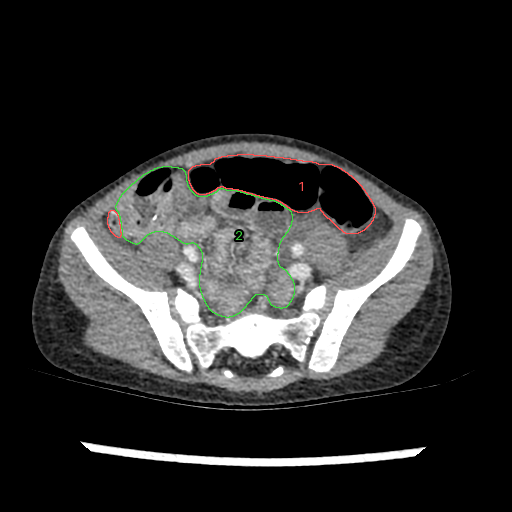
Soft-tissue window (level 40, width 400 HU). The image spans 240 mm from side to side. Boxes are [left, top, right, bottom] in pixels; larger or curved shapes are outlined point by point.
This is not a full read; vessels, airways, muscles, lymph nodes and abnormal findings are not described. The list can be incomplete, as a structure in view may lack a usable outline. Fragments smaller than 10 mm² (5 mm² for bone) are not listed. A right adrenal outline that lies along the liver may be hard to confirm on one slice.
CT, axial slice, 6 y, girl, contrast-enhanced.
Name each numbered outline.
1: large intestine
2: small intestine
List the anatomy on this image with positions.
Small intestine: outline 162,166 182,168 189,188 198,196 206,196 220,188 236,190 274,200 291,211 291,225 279,244 277,254 279,265 294,283 294,294 286,307 275,307 265,295 256,294 239,313 229,317 218,315 208,308 200,291 202,253 196,244 183,243 162,231 148,234 137,244 122,236 120,217 115,208 119,197 143,174
Large intestine: [107, 210, 121, 237]; outline 237,154 283,157 337,166 351,175 367,193 375,207 373,220 358,233 345,233 319,208 297,212 275,199 222,186 206,194 198,194 192,189 188,180 188,170 192,166
Bones: outline 77,228 87,233 109,265 127,282 142,290 165,293 170,315 183,334 189,325 175,306 180,290 196,300 199,321 213,329 251,314 276,320 298,318 305,311 308,294 317,287 323,287 325,299 314,311 319,323 312,332 306,332 302,321 290,323 282,331 291,345 304,347 303,357 296,358 287,346 279,342 270,344 257,355 244,355 233,346 219,346 219,336 211,330 198,334 192,340 200,352 213,353 211,362 202,365 186,341 191,366 187,370 178,367 163,352 141,308 99,276 85,259 71,236; outline 408,220 415,221 420,227 411,255 402,268 376,288 357,310 341,340 333,365 325,371 313,369 310,366 310,360 323,323 334,305 336,294 340,290 352,290 369,283 383,270 392,257
Skin surface: outline 232,134 278,135 317,146 401,192 428,214 446,253 451,301 441,341 417,374 399,385 376,391 279,405 234,406 185,401 101,383 64,371 44,356 32,325 33,298 48,246 66,216 104,186 175,147